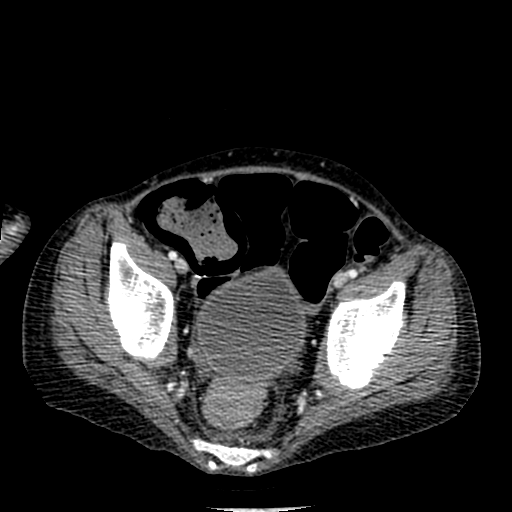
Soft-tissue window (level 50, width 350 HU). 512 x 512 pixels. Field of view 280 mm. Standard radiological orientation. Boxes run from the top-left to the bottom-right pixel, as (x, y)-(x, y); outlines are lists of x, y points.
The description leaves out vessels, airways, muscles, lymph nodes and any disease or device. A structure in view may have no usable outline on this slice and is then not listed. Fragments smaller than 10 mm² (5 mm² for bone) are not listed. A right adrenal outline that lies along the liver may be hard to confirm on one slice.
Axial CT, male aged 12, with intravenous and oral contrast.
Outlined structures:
Large bowel: outline (256, 173) (278, 174) (334, 187) (386, 226) (390, 237) (385, 248) (372, 259) (349, 256) (332, 276) (325, 296) (318, 302) (304, 299) (289, 270) (279, 264) (237, 273) (206, 295) (200, 294) (198, 277) (189, 262) (143, 226) (138, 205) (150, 191) (175, 180); outline (217, 380) (231, 383) (254, 383) (265, 389) (267, 393) (265, 406) (260, 417) (252, 426) (240, 430) (221, 430) (212, 428) (206, 423) (200, 412) (201, 401) (210, 383). Bladder at outline (256, 270) (277, 270) (288, 278) (301, 308) (303, 338) (290, 361) (274, 376) (256, 382) (226, 379) (202, 359) (195, 341) (196, 320) (205, 302) (219, 287). Bone at outline (117, 242) (125, 246) (133, 262) (142, 271) (167, 288) (173, 301) (167, 337) (154, 357) (133, 355) (127, 351) (122, 346) (120, 335) (112, 321) (108, 302) (110, 253) (113, 244); outline (197, 441) (216, 446) (224, 446) (228, 448) (243, 448) (248, 450) (255, 450) (258, 453) (246, 462) (239, 465) (234, 465) (227, 463) (211, 451) (206, 449) (199, 449) (195, 444); outline (395, 282) (403, 285) (402, 324) (391, 350) (374, 369) (366, 384) (361, 387) (342, 384) (328, 364) (328, 329) (332, 315) (341, 303) (371, 299) (385, 292). The body surface (skin) is at outline (246, 146) (306, 152) (351, 168) (369, 181) (407, 222) (455, 260) (471, 292) (479, 330) (481, 363) (471, 393) (448, 420) (380, 446) (335, 453) (265, 475) (233, 477) (206, 473) (171, 454) (150, 449) (57, 409) (40, 393) (22, 354) (22, 314) (32, 270) (54, 231) (76, 210) (93, 200) (136, 186) (195, 158).